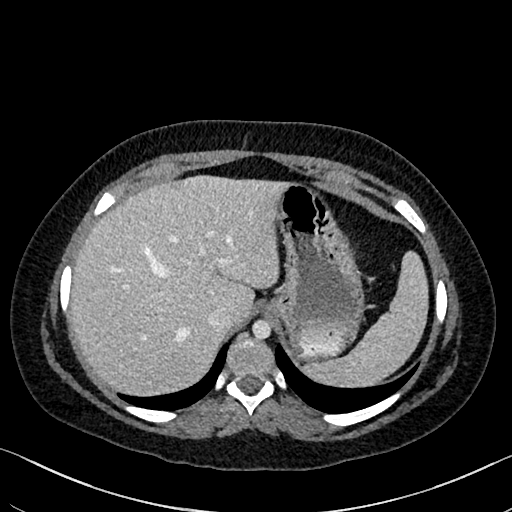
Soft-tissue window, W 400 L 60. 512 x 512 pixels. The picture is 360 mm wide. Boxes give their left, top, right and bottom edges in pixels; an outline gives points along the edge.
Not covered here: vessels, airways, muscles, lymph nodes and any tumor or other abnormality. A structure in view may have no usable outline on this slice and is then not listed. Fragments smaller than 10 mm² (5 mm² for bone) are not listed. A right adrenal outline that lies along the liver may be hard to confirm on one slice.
Axial CT, 9-year-old girl, contrast given.
Structures:
- Liver: outline (199, 175) (289, 183) (281, 191) (274, 211) (277, 279) (269, 287) (252, 291) (253, 310) (244, 321) (235, 322) (232, 311) (226, 306) (218, 307) (208, 315) (207, 326) (218, 330) (221, 335) (208, 369) (198, 380) (164, 394) (121, 392) (96, 375) (74, 331) (70, 306) (78, 258) (98, 223) (119, 205) (151, 188)
- Right lung: outline (222, 349) (225, 352) (225, 359) (215, 382) (205, 394) (192, 403) (184, 407) (178, 407) (176, 409) (153, 409) (151, 407) (137, 405) (126, 399) (127, 397) (153, 398) (155, 396) (165, 396) (167, 394) (175, 394) (177, 392) (191, 388) (210, 371)
- Spinal canal: outline (246, 374) (255, 374) (262, 382) (262, 386) (257, 392) (246, 393) (242, 390) (239, 383)
- Stomach: outline (295, 183) (309, 186) (320, 195) (337, 227) (346, 235) (361, 287) (362, 314) (357, 333) (342, 352) (326, 360) (303, 361) (294, 354) (286, 324) (273, 306) (274, 298) (284, 289) (286, 277) (286, 245) (277, 221) (277, 209) (283, 192)
- Left lung: outline (278, 347) (281, 348) (298, 372) (308, 380) (321, 386) (358, 390) (385, 386) (406, 375) (408, 375) (408, 379) (386, 397) (360, 409) (336, 411) (334, 413) (323, 411) (307, 403) (290, 386) (276, 362) (276, 350)
- Spleen: outline (410, 250) (419, 256) (428, 291) (425, 326) (410, 355) (392, 373) (369, 385) (337, 386) (311, 378) (303, 370) (305, 365) (348, 355) (390, 309) (398, 287) (403, 255)
- Large intestine: left=354, top=243, right=362, bottom=258
- Skeleton: outline (67, 266) (71, 271) (71, 280) (68, 302) (64, 309) (62, 307) (60, 299) (60, 282) (63, 271); outline (105, 193) (111, 195) (114, 201) (106, 209) (96, 214) (95, 210) (98, 202); outline (128, 407) (142, 408) (154, 411) (163, 411) (172, 413) (175, 416) (167, 421) (150, 421) (130, 412) (127, 409); left=216, top=375, right=223, bottom=387; outline (233, 381) (235, 382) (237, 388) (244, 395) (247, 396) (255, 396) (267, 381) (273, 386) (273, 390) (253, 409) (250, 414) (246, 407) (236, 397) (234, 397) (228, 392) (227, 386); left=276, top=372, right=285, bottom=387; outline (396, 394) (398, 394) (397, 398) (385, 409) (361, 421) (351, 423) (348, 425) (336, 425) (327, 421) (324, 418) (326, 415) (348, 414) (362, 410) (373, 406); outline (400, 200) (405, 201) (422, 221) (425, 228) (423, 231) (419, 230) (395, 207) (395, 205); outline (440, 281) (442, 282) (445, 289) (447, 301) (445, 314) (441, 320) (438, 318) (436, 313) (436, 292) (437, 286)
- Outer skin contour: outline (193, 120) (309, 122) (355, 130) (395, 150) (429, 180) (471, 237) (489, 277) (495, 302) (495, 332) (487, 364) (477, 386) (458, 411) (423, 437) (384, 453) (310, 471) (226, 471) (173, 463) (121, 449) (64, 425) (37, 403) (20, 373) (10, 331) (14, 281) (34, 232) (68, 187) (110, 149) (147, 130)